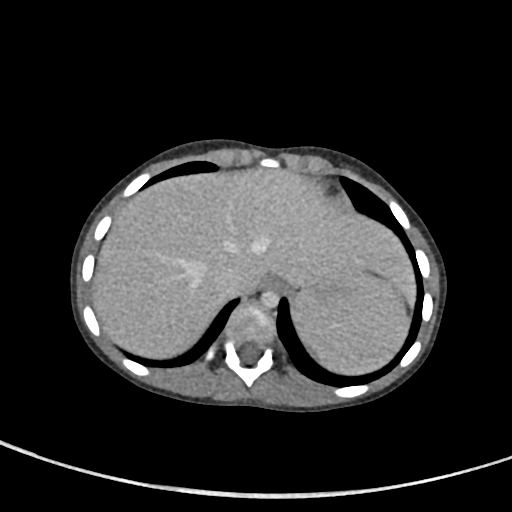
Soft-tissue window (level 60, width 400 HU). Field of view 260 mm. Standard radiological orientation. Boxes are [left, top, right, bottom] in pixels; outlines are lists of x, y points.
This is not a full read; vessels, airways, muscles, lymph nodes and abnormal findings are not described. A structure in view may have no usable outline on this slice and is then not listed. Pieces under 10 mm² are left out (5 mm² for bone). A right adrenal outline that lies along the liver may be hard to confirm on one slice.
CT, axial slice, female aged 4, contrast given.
On this slice:
[{"structure": "spinal canal", "location": ["[238, 342, 259, 362]"]},
{"structure": "right lung", "location": ["outline 189,162 208,162 214,166 214,169 211,171 196,171 194,173 182,173 179,175 172,175 162,179 157,178 167,170 175,168 177,166 181,166 183,164 187,164", "outline 232,302 234,305 229,312 221,330 200,355 188,363 170,363 187,354 204,337 204,335 218,315"]},
{"structure": "left lung", "location": ["outline 419,290 422,293 420,302 421,315 417,332 411,344 389,369 379,376 362,383 356,383 354,385 333,385 309,377 296,366 278,334 278,308 282,300 284,300 287,304 289,321 293,327 293,331 301,347 315,364 334,376 342,376 344,378 367,376 384,369 403,350 414,321", "outline 343,179 350,180 362,186 376,198 378,198 389,209 393,217 401,227 404,236 411,247 414,256 413,260 411,259 411,255 402,238 391,227 389,227 379,219 367,213 363,213 356,207 352,201 352,198 348,194 346,188 342,183"]},
{"structure": "heart", "location": ["outline 323,179 333,179 337,181 348,197 351,204 351,209 344,210 334,206 317,191 315,185"]},
{"structure": "esophagus", "location": ["[263, 275, 278, 289]"]},
{"structure": "liver", "location": ["outline 252,168 303,175 332,207 367,218 390,231 399,241 411,266 415,294 413,306 406,305 392,287 383,283 368,286 316,284 295,289 271,272 262,277 257,290 244,291 241,272 228,266 213,277 215,288 223,298 220,306 185,350 171,357 159,358 130,351 114,342 104,331 96,312 94,280 100,252 122,209 140,192 166,180"]},
{"structure": "spleen", "location": ["outline 375,286 392,290 406,310 406,326 399,347 384,363 368,371 349,374 330,369 301,336 293,312 294,299 302,296 349,296"]},
{"structure": "stomach", "location": ["[301, 286, 361, 295]"]},
{"structure": "bones", "location": ["[82, 255, 93, 280]", "[84, 307, 99, 335]", "[94, 216, 110, 239]", "[123, 360, 148, 375]", "[124, 174, 149, 195]", "[208, 351, 212, 357]", "outline 229,342 232,343 235,353 239,360 239,365 242,368 255,368 259,360 268,349 271,351 271,365 268,369 262,372 250,385 248,385 226,362 226,344", "[262, 160, 277, 167]", "[336, 386, 367, 397]", "[390, 202, 409, 228]", "[401, 342, 420, 366]", "[416, 250, 429, 277]", "[422, 294, 432, 320]"]},
{"structure": "skin surface", "location": ["outline 202,140 335,150 371,168 411,207 437,246 445,270 446,287 433,343 422,363 408,378 383,395 356,405 323,411 280,411 207,405 167,397 134,384 96,356 77,327 70,295 72,255 84,222 101,198 133,170 167,150"]}]